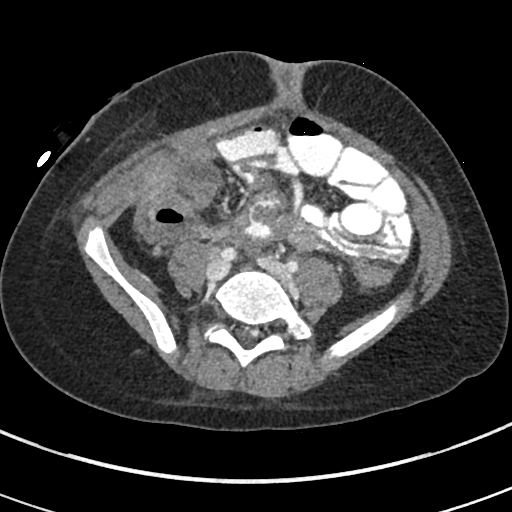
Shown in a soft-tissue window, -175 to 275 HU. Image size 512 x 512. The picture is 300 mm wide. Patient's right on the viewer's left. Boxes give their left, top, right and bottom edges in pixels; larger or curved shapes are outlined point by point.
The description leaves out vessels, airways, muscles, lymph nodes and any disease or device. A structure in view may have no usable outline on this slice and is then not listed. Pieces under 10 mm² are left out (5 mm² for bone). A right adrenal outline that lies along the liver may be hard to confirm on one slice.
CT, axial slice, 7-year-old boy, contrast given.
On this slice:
- Small intestine: outline (294, 114) (313, 118) (378, 161) (397, 181) (407, 199) (412, 224) (411, 247) (402, 263) (393, 265) (372, 258) (348, 262) (321, 250) (300, 251) (286, 241) (272, 243) (261, 251) (250, 253) (204, 238) (183, 238) (157, 256) (141, 245) (131, 228) (134, 208) (144, 191) (173, 164) (220, 136) (254, 125) (278, 125) with a hole (218, 154) (245, 186) (246, 198) (221, 223) (211, 224) (199, 215) (224, 184) (213, 163) with a hole (301, 171) (322, 177) (352, 198) (364, 201) (328, 214) (305, 200) (299, 177)
- Large intestine: left=354, top=261, right=394, bottom=288
- Bones: outline (97, 227) (100, 228) (103, 233) (109, 255) (120, 274) (130, 285) (153, 302) (162, 313) (175, 343) (175, 348) (170, 352) (165, 352) (158, 346) (149, 321) (132, 297) (87, 253) (85, 247) (89, 233); outline (214, 326) (215, 327) (212, 330) (213, 332) (219, 329) (226, 330) (244, 350) (250, 350) (254, 348) (260, 342) (272, 335) (279, 336) (284, 346) (279, 349) (270, 349) (264, 351) (243, 366) (236, 355) (228, 347) (218, 342) (210, 341) (209, 337) (205, 335) (206, 332); outline (242, 272) (259, 272) (274, 279) (287, 296) (299, 318) (308, 327) (310, 335) (298, 338) (289, 330) (288, 323) (281, 317) (266, 322) (248, 323) (228, 313) (216, 297) (216, 293) (227, 281); outline (391, 306) (395, 306) (396, 309) (392, 319) (374, 336) (344, 355) (338, 356) (331, 354) (331, 347) (333, 345) (383, 313)
- Skin surface: outline (234, 50) (256, 52) (288, 62) (339, 60) (357, 64) (395, 85) (437, 129) (475, 194) (510, 293) (510, 330) (496, 358) (485, 370) (438, 397) (334, 427) (296, 432) (270, 430) (223, 434) (135, 421) (94, 409) (56, 389) (23, 358) (1, 321) (1, 254) (41, 178) (50, 172) (62, 149) (81, 127) (124, 88) (181, 62)